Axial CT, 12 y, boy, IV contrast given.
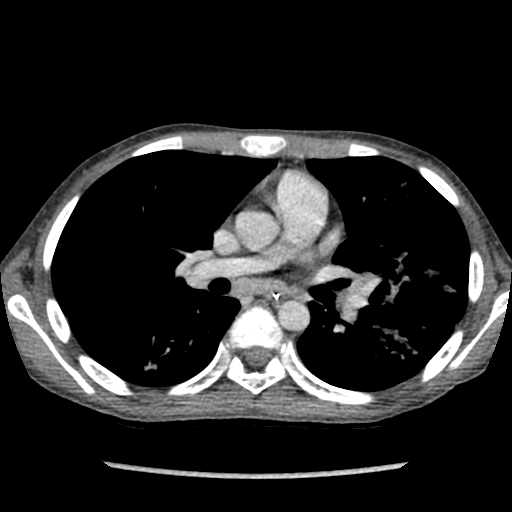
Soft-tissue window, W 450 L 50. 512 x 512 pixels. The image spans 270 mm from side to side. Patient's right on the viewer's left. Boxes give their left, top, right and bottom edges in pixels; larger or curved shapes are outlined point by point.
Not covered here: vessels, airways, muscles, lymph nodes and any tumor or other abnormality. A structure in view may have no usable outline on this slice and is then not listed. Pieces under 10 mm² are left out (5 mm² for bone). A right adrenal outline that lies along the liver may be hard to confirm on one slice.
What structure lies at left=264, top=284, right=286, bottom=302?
Esophagus.
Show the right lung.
Outline (163, 150) (240, 156) (272, 160) (275, 164) (214, 229) (209, 248) (192, 251) (170, 248) (183, 257) (173, 269) (175, 278) (182, 279) (192, 290) (211, 294) (210, 283) (224, 278) (229, 288) (217, 295) (234, 298) (239, 303) (213, 356) (202, 369) (178, 383) (141, 385) (123, 379) (82, 346) (72, 330) (70, 318) (56, 298) (52, 261) (64, 228) (86, 191) (123, 162) with a hole (149, 354) (158, 364) (155, 372) (142, 369).
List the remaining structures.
- Spinal canal: left=245, top=347, right=267, bottom=366
- Left lung: outline (366, 156) (394, 160) (418, 174) (453, 207) (469, 245) (467, 302) (448, 337) (410, 377) (369, 391) (339, 387) (321, 379) (306, 366) (298, 352) (298, 340) (312, 318) (309, 304) (315, 302) (325, 312) (328, 310) (311, 293) (315, 286) (327, 286) (340, 279) (345, 282) (342, 287) (332, 290) (335, 296) (333, 309) (338, 319) (331, 330) (335, 334) (343, 334) (362, 315) (361, 310) (370, 304) (372, 293) (385, 279) (389, 286) (388, 292) (382, 295) (381, 306) (392, 305) (401, 286) (412, 281) (402, 262) (409, 253) (407, 250) (391, 257) (397, 263) (393, 269) (399, 277) (397, 281) (384, 277) (381, 271) (355, 271) (333, 260) (338, 247) (350, 235) (338, 200) (311, 172) (307, 162) with a hole (428, 267) (438, 269) (442, 275) (428, 279) (423, 273) with a hole (444, 283) (457, 291) (451, 294) (444, 292) (439, 287) with a hole (373, 323) (397, 327) (418, 354) (413, 356) (408, 351) (403, 360) (391, 354) (373, 339) (379, 333) (370, 327)
- Skeleton: outline (15, 295) (20, 295) (26, 301) (33, 318) (49, 338) (56, 351) (62, 359) (75, 370) (92, 388) (92, 393) (88, 393) (84, 390) (73, 376) (58, 361) (40, 335) (29, 324) (17, 318) (10, 312) (7, 303) (9, 299); outline (76, 196) (77, 200) (61, 230) (50, 263) (46, 268) (44, 266) (43, 261) (43, 252) (48, 234) (60, 212); outline (49, 300) (53, 300) (56, 302) (67, 323) (69, 335) (66, 341) (61, 340) (56, 335) (49, 321) (47, 314) (47, 302); outline (81, 356) (91, 359) (118, 377) (124, 383) (129, 393) (115, 393) (95, 381) (82, 367) (79, 359); outline (178, 136) (181, 138) (181, 147) (158, 149) (138, 155) (133, 154) (137, 150) (148, 144); outline (289, 342) (299, 362) (315, 377) (331, 386) (368, 395) (370, 400) (364, 403) (348, 404) (322, 399) (299, 385) (285, 368) (283, 377) (259, 392) (253, 393) (228, 376) (228, 366) (208, 386) (195, 393) (170, 393) (173, 388) (205, 369) (215, 357) (221, 343) (231, 360) (236, 357) (240, 361) (246, 374) (255, 372) (262, 374) (273, 358) (282, 361) (281, 345) (287, 345); left=231, top=307, right=281, bottom=347; left=241, top=136, right=285, bottom=155; left=349, top=144, right=376, bottom=155; outline (420, 168) (426, 168) (439, 176) (453, 190) (458, 202) (454, 204) (449, 201) (423, 176) (420, 171); outline (457, 332) (461, 332) (462, 335) (461, 341) (455, 353) (440, 371) (433, 377) (424, 381) (423, 374) (427, 364) (449, 339); outline (505, 292) (507, 293) (507, 296) (506, 302) (504, 303) (504, 311) (494, 319) (485, 329) (461, 362) (456, 367) (451, 367) (450, 364) (484, 327) (490, 317) (496, 299); left=469, top=252, right=483, bottom=300
- Outer skin contour: outline (178, 123) (365, 132) (414, 146) (444, 163) (471, 193) (511, 256) (510, 303) (484, 368) (427, 405) (384, 420) (351, 424) (253, 419) (144, 423) (99, 413) (63, 399) (41, 386) (24, 364) (1, 301) (1, 257) (54, 190) (82, 162) (130, 136)